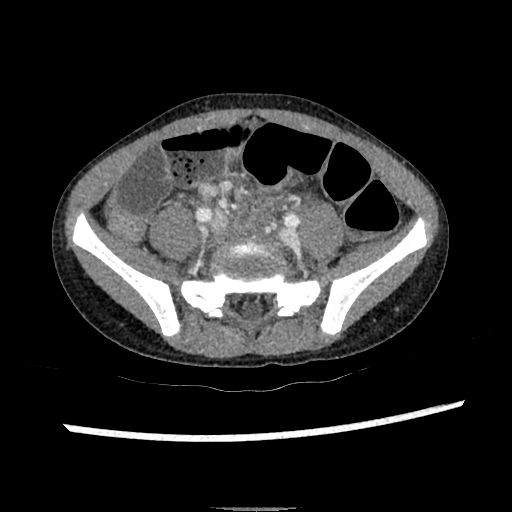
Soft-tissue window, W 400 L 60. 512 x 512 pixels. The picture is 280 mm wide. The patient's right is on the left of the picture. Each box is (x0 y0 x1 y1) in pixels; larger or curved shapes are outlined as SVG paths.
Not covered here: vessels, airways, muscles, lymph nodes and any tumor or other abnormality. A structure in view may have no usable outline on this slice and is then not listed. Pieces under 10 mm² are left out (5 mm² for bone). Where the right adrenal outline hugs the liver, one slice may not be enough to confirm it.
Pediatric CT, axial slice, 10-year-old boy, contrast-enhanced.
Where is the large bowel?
Outline M111 195H113L115 204L120 209L129 214L142 215L146 219V231L142 240L138 244L135 245L120 241L108 229L104 212L106 202Z; outline M268 121L345 142L355 148L392 194L400 212L398 229L378 241L350 247L342 222V206L325 193L316 176L305 183L282 189H262L243 168L241 154L258 126Z.
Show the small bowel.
Outline M240 119L261 121L253 128L239 153L242 178L248 176L259 190L266 193L291 189L315 194L322 200L303 206L301 197L288 193L281 205L283 223L268 222L263 229L265 236L260 237L225 236L230 213L251 195L249 190L227 178L216 183L207 181L194 188L174 189L159 204L151 222L144 214L127 211L118 204L115 188L121 176L153 142Z.
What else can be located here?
Bone: outline M80 214H83L92 231L114 255L140 273L159 280L168 286L179 324L176 333L165 335L155 314L140 294L98 257L73 241L74 226Z; outline M219 274L245 282L270 278L277 274L281 275L283 281L289 284L315 280L320 291L310 304L302 305L291 315L278 314L281 307L277 304L275 292H229L224 295V302L219 308L222 314L211 316L190 304L183 296L181 286L185 281L213 282L214 277Z; (235 244 251 253); outline M419 218L424 222L426 244L395 262L370 282L350 306L339 331L334 334L323 331L321 323L333 281L367 267L383 257L409 233Z
Body surface (skin): outline M220 93H276L321 104L378 138L429 181L441 200L447 219V256L432 296L400 332L366 351L339 359L297 365L201 367L162 361L130 351L101 334L76 309L59 279L52 251L54 216L64 190L92 159L146 122L188 100Z